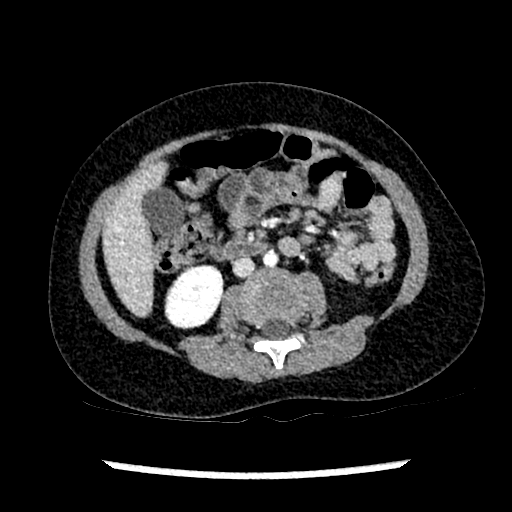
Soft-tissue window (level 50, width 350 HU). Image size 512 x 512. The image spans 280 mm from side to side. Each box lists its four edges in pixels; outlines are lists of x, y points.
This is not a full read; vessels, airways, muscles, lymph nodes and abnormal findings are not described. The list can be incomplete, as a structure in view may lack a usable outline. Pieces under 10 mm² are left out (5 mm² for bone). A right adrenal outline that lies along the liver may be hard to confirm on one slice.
Transverse CT slice, 4-year-old male, with intravenous contrast.
Anatomy:
- Liver: outline (162, 161) (167, 164) (163, 181) (145, 188) (137, 203) (141, 218) (151, 235) (153, 265) (152, 307) (142, 317) (134, 315) (124, 305) (114, 288) (103, 254) (102, 227) (110, 205) (125, 185) (144, 168); 16.8 cm²
- Gallbladder: outline (151, 187) (165, 188) (171, 191) (176, 195) (181, 203) (183, 209) (181, 223) (179, 227) (169, 235) (161, 235) (153, 231) (144, 220) (140, 211) (140, 197) (145, 190); 5.0 cm²
- Duodenum: outline (231, 239) (244, 240) (250, 242) (267, 242) (269, 244) (269, 248) (261, 253) (252, 256) (225, 259) (223, 256) (224, 245) (228, 240); 2.1 cm²
- Small intestine: outline (174, 165) (179, 165) (190, 174) (199, 178) (210, 180) (212, 182) (209, 191) (198, 200) (198, 203) (201, 206) (201, 208) (197, 213) (189, 214) (186, 211) (184, 197) (175, 186) (169, 175) (169, 170); outline (325, 147) (369, 171) (394, 210) (396, 231) (392, 243) (396, 255) (365, 273) (356, 286) (339, 283) (325, 263) (344, 220) (340, 212) (323, 212) (312, 205) (286, 203) (270, 208) (247, 228) (230, 231) (217, 196) (220, 183) (231, 176) (248, 173) (258, 167) (288, 170) (293, 166) (307, 165); outline (285, 235) (294, 238) (299, 245) (299, 253) (294, 257) (288, 257) (284, 255) (278, 247) (278, 240); 39.6 cm²
- Large intestine: outline (203, 212) (211, 215) (214, 224) (215, 240) (211, 248) (197, 256) (191, 264) (173, 273) (160, 272) (156, 268) (153, 259) (153, 249) (158, 236) (168, 237) (173, 235) (189, 218); outline (260, 128) (285, 130) (307, 136) (319, 144) (319, 149) (306, 163) (295, 163) (278, 156) (217, 179) (192, 173) (177, 158) (176, 150) (182, 144); outline (394, 261) (396, 263) (395, 270) (391, 278) (387, 282) (379, 286) (370, 288) (367, 288) (363, 285) (363, 279) (366, 275) (379, 266); 23.2 cm²
- Right kidney: outline (199, 265) (213, 266) (219, 271) (222, 279) (221, 298) (208, 320) (196, 327) (181, 328) (167, 319) (164, 311) (165, 297) (178, 275) (188, 268); 8.7 cm²
- Bones: outline (299, 335) (303, 337) (303, 341) (300, 343) (300, 346) (298, 348) (292, 349) (285, 354) (282, 366) (279, 369) (276, 367) (274, 361) (267, 352) (256, 351) (254, 349) (254, 344) (258, 341) (279, 341) (291, 339) (293, 337) (296, 339)
- Skin surface: outline (254, 81) (304, 86) (350, 100) (384, 121) (414, 150) (458, 214) (479, 255) (484, 302) (477, 329) (464, 351) (443, 371) (415, 389) (386, 399) (358, 402) (295, 399) (199, 421) (153, 417) (112, 403) (90, 390) (73, 373) (58, 349) (50, 324) (50, 251) (66, 190) (94, 148) (135, 114) (190, 90)